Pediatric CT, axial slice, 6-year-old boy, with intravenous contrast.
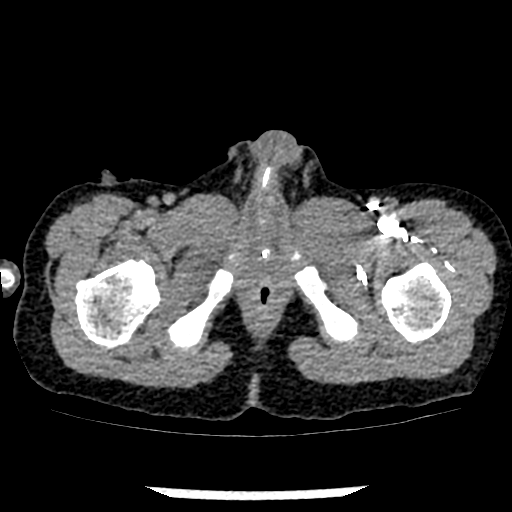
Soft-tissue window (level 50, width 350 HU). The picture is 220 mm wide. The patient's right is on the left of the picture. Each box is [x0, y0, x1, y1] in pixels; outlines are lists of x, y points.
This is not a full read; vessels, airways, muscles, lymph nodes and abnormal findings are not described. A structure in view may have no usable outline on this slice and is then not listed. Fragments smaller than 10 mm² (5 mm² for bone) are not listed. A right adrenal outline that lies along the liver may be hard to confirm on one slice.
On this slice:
[{"structure": "right proximal femur", "location": ["outline 128,260 141,260 151,267 159,300 126,342 119,345 96,343 88,338 80,324 76,305 77,284"]},
{"structure": "rectum", "location": ["outline 265,277 271,280 274,295 269,310 265,315 261,316 258,314 256,310 255,293 259,281"]},
{"structure": "left proximal femur", "location": ["outline 421,262 428,263 434,269 450,295 450,303 445,319 436,332 418,341 408,341 388,318 382,292 391,278 406,273"]},
{"structure": "other bones", "location": ["outline 219,270 227,271 232,275 232,282 229,290 212,308 205,321 198,341 188,347 177,346 170,338 168,331 169,328 181,317 205,301 209,295 210,285", "outline 307,266 313,267 316,270 318,277 325,285 323,293 328,300 348,314 356,322 356,333 351,339 338,340 326,331 319,311 305,294 295,278 295,275"]},
{"structure": "skin surface", "location": ["outline 269,132 280,132 298,140 315,155 330,176 345,185 362,189 411,182 451,186 482,200 510,228 511,272 507,298 510,307 475,384 457,397 430,405 385,408 328,421 290,419 257,412 225,421 166,419 57,393 41,385 28,370 18,348 14,307 1,292 0,266 1,260 9,260 21,252 46,207 59,194 84,182 118,185 137,178 169,183 188,180 219,162 241,142"]}]